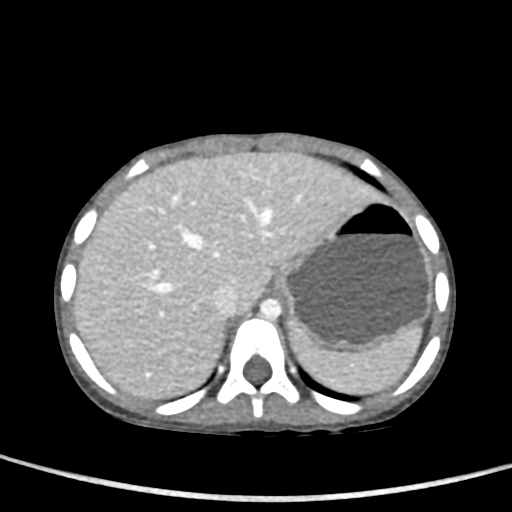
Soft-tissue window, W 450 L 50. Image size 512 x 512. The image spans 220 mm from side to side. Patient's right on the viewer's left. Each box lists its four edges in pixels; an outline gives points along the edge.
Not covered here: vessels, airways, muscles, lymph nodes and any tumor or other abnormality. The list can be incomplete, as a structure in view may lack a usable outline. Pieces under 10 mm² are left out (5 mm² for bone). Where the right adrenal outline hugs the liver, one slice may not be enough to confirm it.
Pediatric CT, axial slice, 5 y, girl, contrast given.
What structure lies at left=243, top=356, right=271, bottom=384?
Spinal canal.
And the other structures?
- Left lung: outline (307, 378) (319, 385) (323, 389) (335, 393) (337, 395) (341, 395) (342, 397) (326, 394) (314, 388) (308, 383) (306, 379); left=357, top=171, right=373, bottom=182
- Liver: outline (246, 151) (296, 153) (319, 158) (345, 170) (383, 195) (370, 197) (350, 209) (302, 250) (273, 269) (255, 303) (226, 324) (219, 359) (200, 386) (178, 397) (161, 400) (136, 397) (120, 390) (102, 374) (88, 353) (74, 313) (84, 251) (98, 218) (127, 185) (158, 167) (185, 158)
- Spleen: outline (289, 320) (317, 346) (339, 352) (358, 352) (373, 348) (416, 326) (421, 326) (422, 332) (413, 359) (394, 384) (378, 391) (356, 395) (321, 383) (303, 367) (290, 343) (287, 331)
- Stomach: outline (373, 199) (397, 205) (415, 229) (432, 271) (431, 310) (424, 321) (381, 343) (362, 349) (327, 347) (312, 339) (290, 315) (288, 301) (275, 285) (275, 276) (283, 264) (300, 255) (349, 213)
- Skeleton: left=61, top=264, right=76, bottom=300; outline (71, 334) (75, 334) (79, 338) (96, 369) (114, 390) (114, 393) (107, 391) (97, 384) (83, 369) (72, 351) (69, 341); left=74, top=210, right=96, bottom=243; left=127, top=159, right=148, bottom=177; left=156, top=390, right=204, bottom=414; outline (255, 318) (271, 323) (276, 329) (284, 353) (285, 375) (298, 394) (298, 398) (294, 402) (288, 401) (274, 391) (269, 393) (260, 391) (271, 378) (272, 368) (270, 363) (258, 353) (252, 354) (242, 369) (243, 377) (253, 386) (255, 393) (240, 392) (225, 403) (218, 400) (218, 394) (230, 372) (230, 354) (237, 330) (245, 321); left=252, top=398, right=262, bottom=417; left=314, top=392, right=359, bottom=414; left=361, top=159, right=380, bottom=175; outline (434, 337) (437, 337) (439, 339) (439, 348) (428, 369) (411, 387) (401, 393) (394, 394) (412, 372) (427, 345); left=415, top=215, right=439, bottom=253; left=435, top=272, right=448, bottom=311
- Outer skin contour: outline (264, 132) (306, 134) (357, 148) (396, 175) (425, 207) (445, 240) (455, 279) (453, 328) (439, 371) (426, 390) (394, 417) (333, 433) (192, 433) (145, 427) (107, 414) (85, 394) (72, 376) (56, 329) (55, 273) (74, 219) (108, 178) (146, 150) (202, 135)